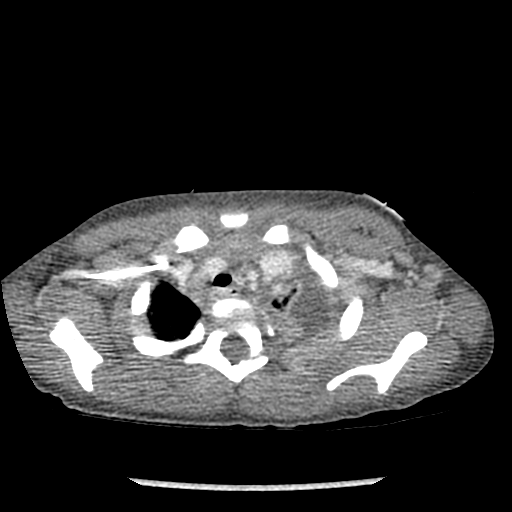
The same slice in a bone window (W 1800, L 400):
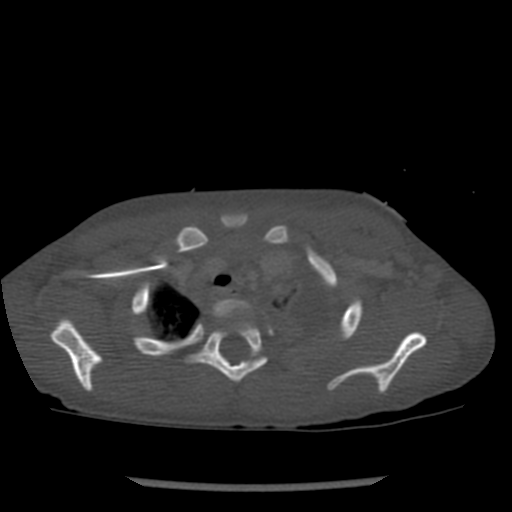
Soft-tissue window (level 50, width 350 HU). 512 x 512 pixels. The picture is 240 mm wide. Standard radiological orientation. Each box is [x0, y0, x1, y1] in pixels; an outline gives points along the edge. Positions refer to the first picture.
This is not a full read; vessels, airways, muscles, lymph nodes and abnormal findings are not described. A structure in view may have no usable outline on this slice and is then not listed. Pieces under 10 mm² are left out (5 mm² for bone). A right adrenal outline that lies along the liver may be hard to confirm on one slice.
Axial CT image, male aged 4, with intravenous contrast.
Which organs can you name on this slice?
Spinal canal, right lung and esophagus.
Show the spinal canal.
Outline 231,335 239,335 246,341 248,351 245,359 229,360 222,353 221,344 226,338.
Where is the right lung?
Outline 164,286 170,287 178,294 186,298 198,311 198,315 191,327 182,337 170,332 165,335 164,327 158,321 156,313 152,307 155,293.
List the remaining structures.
Esophagus: [210, 288, 230, 303]
Skeleton: outline 62,318 70,320 83,338 102,358 102,361 91,371 92,389 90,391 86,390 77,379 73,372 69,356 66,352 57,346 50,338 49,335 54,329 56,323; outline 144,282 149,283 148,304 143,312 136,315 131,312 131,302 133,296 140,287 140,285; outline 199,323 204,328 203,336 199,341 180,347 170,353 160,356 151,356 141,353 133,342 133,339 139,335 152,337 157,340 169,343 177,342 185,339; outline 191,225 194,225 200,229 206,235 208,241 204,245 193,250 178,252 178,246 174,240 182,228; outline 215,330 221,330 227,333 221,339 219,351 231,365 238,364 242,360 255,359 260,356 265,356 267,361 262,366 248,373 237,382 231,380 210,365 199,362 186,362 185,359 189,355 198,352 206,342 208,336; outline 228,298 243,300 250,306 241,310 239,308 234,308 231,312 231,315 229,316 219,317 214,315 212,313 213,305; [220, 214, 247, 227]; outline 246,322 256,327 260,333 262,348 258,354 254,356 250,355 251,350 249,344 245,338 237,331 240,327 239,324; [263, 225, 288, 243]; [268, 326, 273, 335]; outline 307,246 309,246 319,256 325,259 333,268 338,278 338,282 334,287 330,287 323,283 321,276 309,263 306,253; outline 414,331 423,334 427,341 423,347 408,357 384,392 381,393 378,391 376,379 369,374 351,375 333,389 330,390 327,388 327,385 331,380 348,370 358,366 379,364 388,360 392,356 400,341 407,334; outline 356,297 361,301 361,318 357,329 354,333 349,338 343,339 340,335 341,317 350,303
Outer skin contour: outline 250,189 342,190 371,196 389,206 418,238 471,284 485,302 491,317 493,343 482,368 461,385 404,409 292,429 202,429 101,419 70,409 37,385 22,359 1,303 1,280 6,275 94,214 120,202 166,193